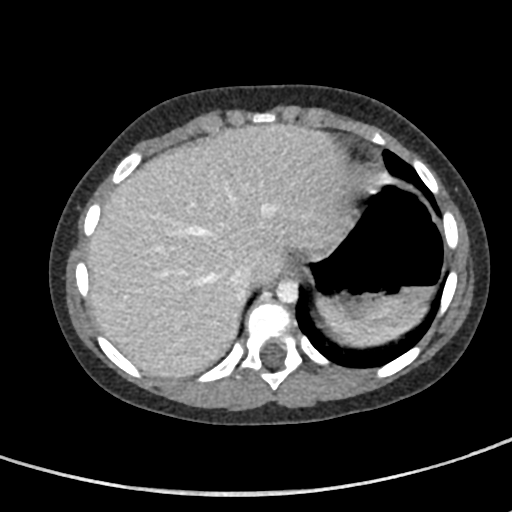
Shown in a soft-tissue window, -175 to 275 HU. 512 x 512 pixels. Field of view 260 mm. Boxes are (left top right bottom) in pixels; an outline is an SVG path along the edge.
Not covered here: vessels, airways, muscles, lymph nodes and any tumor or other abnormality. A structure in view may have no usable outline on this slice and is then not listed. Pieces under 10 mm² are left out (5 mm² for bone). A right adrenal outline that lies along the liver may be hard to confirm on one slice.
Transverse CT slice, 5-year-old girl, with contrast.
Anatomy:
The liver is at outline M264 124L294 125L323 131L376 177L353 196L349 224L330 249L325 252L290 251L281 273L274 280L246 292L235 337L220 358L184 377L168 378L147 373L110 342L92 307L88 248L104 206L133 172L160 154L206 136Z. The spinal canal is at (260 342 286 368). The esophagus is at (286 252 309 274). The left lung is at outline M300 303L304 304L303 310L307 318L306 323L313 329V333L316 334L319 340L323 343L324 348H328L338 353V355L335 356L338 359L342 356H351L355 360L359 356H372L375 354H381L388 350L396 348L407 340L412 339L420 331L421 335L409 348L384 363H380L378 365H366L362 367L356 365H347L327 357L300 328V324L298 322V307Z; outline M385 152H390L394 154L408 166H410L415 171L417 177L422 182L428 195L413 181H409L402 176L393 173L386 166V162L384 159Z. The stomach is at outline M383 176L411 186L427 200L443 230L445 264L436 288L424 302L391 321H363L345 314L328 298L315 292L308 277L307 262L312 254H327L343 240L354 218L355 197Z. Spleen at outline M318 296L331 303L349 320L366 324L394 323L404 319L424 306H427V310L416 324L395 337L370 345L351 346L341 343L328 331L318 312L316 304Z. Bones: (76 265 87 293); (84 206 99 233); outline M102 339L109 342L121 355L132 364L136 370V374L132 375L128 373L114 363L107 356L100 345V341Z; outline M134 154L139 158L138 163L124 178L119 181H116L114 179V173L116 169L124 159Z; outline M264 304L280 306L287 313L289 320L281 335L269 337L261 345L259 349V367H247L239 361L228 374L209 381L203 380L202 377L221 363L235 346L237 345L244 351L246 350L249 338L248 322L250 315L254 309Z; (256 114 271 121); outline M286 337L291 338L293 340L299 354L300 361L294 369L289 372L276 386L273 387L267 382L264 377L266 374L276 373L284 368L285 359L287 355V349L284 340Z; (302 339 324 362); outline M412 349H415L417 353L409 363L390 375L383 376L379 373V371L384 366Z; (415 163 436 189); (442 275 455 307); (444 214 457 245). The skin surface is at outline M271 84L328 86L373 98L405 117L444 154L470 191L487 238L489 288L477 328L454 365L425 389L382 407L333 419L282 425H219L170 417L127 403L102 388L85 371L70 349L54 312L49 260L54 233L64 207L78 182L111 142L154 106L198 90Z.